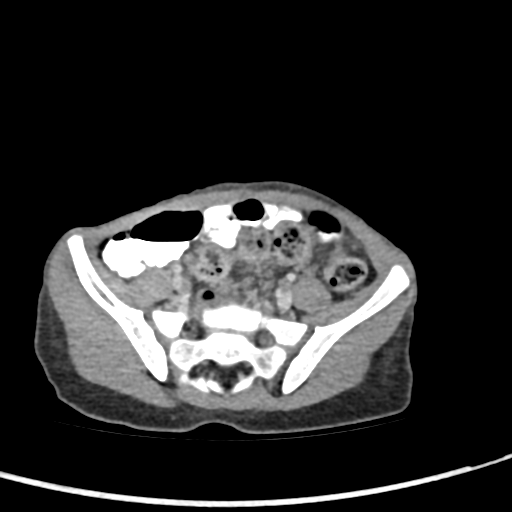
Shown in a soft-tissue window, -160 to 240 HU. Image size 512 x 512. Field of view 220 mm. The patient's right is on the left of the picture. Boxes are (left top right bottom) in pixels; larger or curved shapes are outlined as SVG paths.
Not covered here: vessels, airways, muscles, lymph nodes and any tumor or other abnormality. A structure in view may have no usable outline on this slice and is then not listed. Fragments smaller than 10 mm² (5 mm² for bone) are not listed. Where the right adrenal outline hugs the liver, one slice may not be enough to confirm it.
CT, axial slice, 3 y, female, contrast given.
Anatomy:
Large intestine: outline M167 208L200 209L203 212L204 225L199 237L189 243V247L179 259L163 267H149L132 277H122L112 271L102 257L109 239L117 231Z; outline M281 221L295 222L313 231L315 244L309 261L284 266L277 264L272 258L257 263L238 259L232 264L228 273L218 281H204L190 272V267L197 259L199 247L214 244L225 250H234L237 247L238 234L243 228L257 226L270 230Z; (197 288 218 304); (262 280 273 289); outline M336 244L341 245L343 249L351 256L363 260L367 268V275L364 280L357 286L346 291H337L330 288L324 279V270L328 262V256L335 248Z
Small intestine: outline M245 196H253L301 211L321 209L330 212L343 223L344 240L321 244L311 227L299 221L280 219L270 228L257 224L244 225L237 232L235 246L230 249L213 242L204 243L202 241L206 221L204 210Z
Bones: outline M73 235L81 237L91 265L108 289L120 301L143 313L145 322L152 329L156 341L162 347L166 357L167 373L164 380L158 379L150 371L120 325L82 285L67 242Z; outline M155 310L167 312L181 311L185 314L186 319L182 323L180 330L175 337H168L159 330L152 316V313Z; outline M214 332L242 335L260 350L277 346L285 352V358L270 377L255 374L254 366L247 360L222 364L212 358H204L185 371L171 359L170 348L176 340L196 342L206 339Z; (181 374 220 391); outline M230 305L257 311L262 317L268 319H280L305 324L306 328L300 338L293 345H290L278 343L276 337L260 322L258 326L251 331H239L232 328H215L204 323L203 314L205 310H214Z; (234 376 253 391); outline M395 265L400 266L405 272L409 281L407 286L382 308L342 334L321 357L308 376L294 389L285 393L282 387L286 372L291 362L313 335L315 328L335 323L360 308L376 292Z
Skin surface: outline M263 181L290 182L322 194L362 218L410 260L416 276L417 297L411 336L412 388L406 405L390 416L364 423L308 432L258 435L221 426L180 433L143 431L96 421L66 404L50 384L38 359L34 341L42 275L47 258L59 239L76 228L154 210L208 185Z